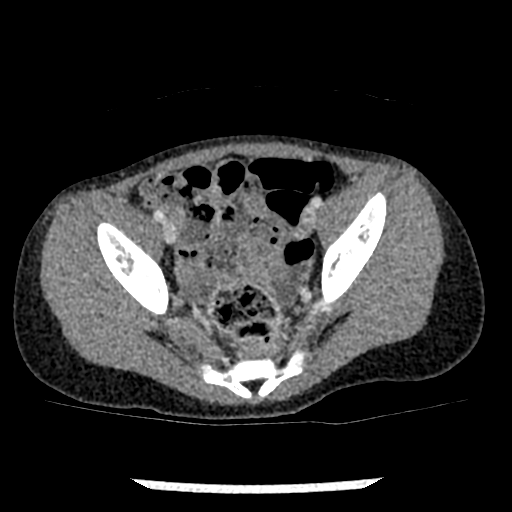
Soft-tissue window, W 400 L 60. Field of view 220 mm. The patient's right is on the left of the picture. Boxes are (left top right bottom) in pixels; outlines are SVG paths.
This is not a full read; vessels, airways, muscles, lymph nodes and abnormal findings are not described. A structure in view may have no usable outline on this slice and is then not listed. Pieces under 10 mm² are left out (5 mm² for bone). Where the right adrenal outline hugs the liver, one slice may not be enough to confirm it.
Axial CT image, 5-year-old female, with intravenous contrast.
Anatomy:
- Large intestine: outline M195 164H204L213 170L216 219L213 231L205 239L194 244H183L180 242L173 217L167 212L152 209L140 195L138 187L150 175L173 172Z; outline M260 155L325 160L334 169L335 183L332 188L310 198L301 212L298 223L290 226L266 207L263 188L248 171V161Z
- Small intestine: outline M228 157L241 160L247 173L259 184L267 211L288 227L305 232L315 242L313 271L288 307L283 306L264 285L247 277L219 282L204 305L192 303L178 290L174 274L175 249L200 244L214 232L218 217L216 165Z
- Rectum: outline M235 279H247L256 283L270 293L281 308L279 347L269 355L247 357L227 334L212 323L208 315V307L216 287Z
- Bones: outline M101 223H108L115 227L157 264L168 293L167 305L163 313L157 314L143 306L110 271L97 239V230Z; outline M297 352L303 355L300 365L301 371L282 380L264 396H261L258 392L267 380L266 377L242 380L240 384L251 394L250 397L245 398L225 386L206 382L203 376V366H209L213 370L225 374L240 362L268 359L273 363L277 371H281L288 365L291 358Z; outline M377 193L384 197L386 206L384 224L378 242L349 287L340 296L324 305L328 309H323L321 274L324 256L328 248Z
- Skin surface: outline M242 134L291 136L382 152L408 162L423 173L461 220L481 275L483 324L467 355L447 371L430 378L357 385L333 393L299 412L263 419H194L96 406L71 399L40 380L26 364L16 340L13 296L24 242L47 205L77 182L158 152L199 140Z